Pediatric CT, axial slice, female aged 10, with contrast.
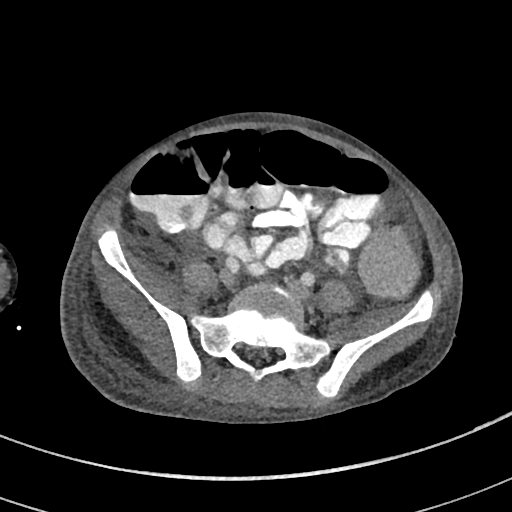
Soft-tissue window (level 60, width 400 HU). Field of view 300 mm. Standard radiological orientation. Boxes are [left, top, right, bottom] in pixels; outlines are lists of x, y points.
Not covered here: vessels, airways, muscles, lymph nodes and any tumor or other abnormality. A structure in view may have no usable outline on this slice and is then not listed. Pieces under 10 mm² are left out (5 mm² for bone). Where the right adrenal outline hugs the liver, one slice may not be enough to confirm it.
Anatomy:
- Large intestine: outline 229,128 255,128 262,135 272,129 292,128 338,148 348,156 378,164 388,176 388,187 381,193 359,195 345,195 332,188 293,187 280,182 261,166 257,180 246,187 231,188 224,173 210,184 205,215 201,227 194,234 164,235 136,213 128,189 134,175 148,159 187,136; outline 383,216 391,216 402,223 419,254 424,270 423,280 418,288 399,300 384,299 369,293 360,282 357,272 358,257 376,223; 65.1 cm²
- Small intestine: outline 262,170 290,188 334,190 348,197 382,195 385,198 388,209 374,221 363,244 352,251 350,268 344,276 325,262 324,246 317,241 312,246 308,261 290,260 260,277 251,276 239,258 212,249 203,242 203,225 212,185 223,175 230,189 242,190 253,185 with a hole 258,227 294,227 298,234 289,238 275,234 252,236 251,230; 42.0 cm²
- Bones: outline 111,230 117,236 123,257 135,279 153,299 183,318 189,342 199,360 200,373 196,378 186,381 178,375 176,351 167,322 146,296 106,260 98,241 103,234; outline 242,309 255,310 263,318 282,317 291,322 302,335 325,342 329,350 312,365 288,367 264,374 255,380 246,369 234,365 225,356 212,355 206,351 202,346 201,334 192,322 195,317 221,318 with a hole 237,341 281,347 286,357 257,371 231,350; [275, 288, 286, 295]; outline 426,292 428,292 432,298 432,309 427,319 406,325 365,349 351,365 334,395 325,396 319,391 317,385 320,378 329,371 338,352 346,344 376,334 393,325 403,318
- Skin surface: [1, 246, 17, 309]; outline 244,112 301,116 346,132 402,173 438,212 457,248 463,285 453,341 444,357 426,375 380,401 328,417 296,423 233,425 163,417 128,409 100,393 75,366 62,338 60,291 70,252 90,205 120,170 164,139 207,120